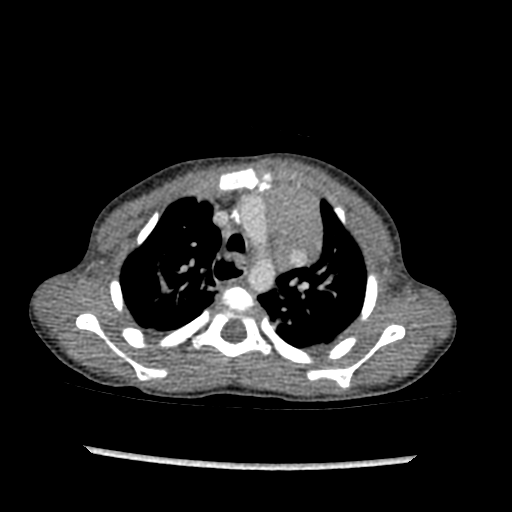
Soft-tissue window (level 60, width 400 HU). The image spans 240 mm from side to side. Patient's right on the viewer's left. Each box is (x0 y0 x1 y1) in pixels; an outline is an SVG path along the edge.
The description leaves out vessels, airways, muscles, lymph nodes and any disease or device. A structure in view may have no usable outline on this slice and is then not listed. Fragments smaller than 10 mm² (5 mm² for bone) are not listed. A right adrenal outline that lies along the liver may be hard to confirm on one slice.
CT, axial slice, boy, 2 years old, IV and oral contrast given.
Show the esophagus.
At (212 253 250 284).
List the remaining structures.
- Spinal canal: (221 319 246 343)
- Right lung: outline M186 198H192L198 204L207 203L211 207V222L219 231V247L211 262L196 271L200 276L197 288L211 293V301L192 319L177 327H146L136 319L126 302L120 280L122 269L128 258L148 239L167 208Z with a hole M156 256L171 286L190 280L177 307L165 296L156 305L152 302L159 289L154 265Z with a hole M192 256L196 258V266L192 270L180 275L171 271Z
- Left lung: outline M324 203L359 252L365 270L363 297L357 314L336 333L318 341L297 345L288 337L290 334L298 335L292 317L295 311L282 304L275 315H271L259 298L272 292L280 301L288 303L290 299L281 291L277 280L300 268L307 269L314 276H324L313 287L299 275L288 279L287 286L295 290L302 302L309 290L326 292L333 300L338 297L340 294L332 285L340 273L328 270L330 261L324 253Z
- Bones: outline M84 313H90L95 317L99 325V328L105 337L127 358L148 369L163 370L166 372V374L162 377H150L146 379H140L136 373L135 368L125 358L115 352L106 342L105 339L91 330L82 329L76 325V319L81 314Z; (110 281 122 309); (123 328 143 347); (137 214 157 243); outline M205 311L208 312L209 318L190 336L175 345H162V341L166 337L184 327Z; outline M218 314H223L226 316L228 314H232L227 317L228 318L219 333L220 337L224 341L231 344H237L243 341L247 337V331L243 320L245 318L252 319L255 322L261 338L270 346L269 352L265 354L258 349H254L235 356H228L210 344H202L199 347H195L193 340L208 329L215 316Z; (219 169 258 189); (223 287 252 309); outline M264 318L267 319L269 324L273 327V331L284 342L302 351L309 360L303 363L295 362L284 357L276 349L272 339L262 329L261 323Z; outline M392 324L400 325L403 327V336L376 349L352 372L349 379V385L346 387H342L334 379L328 377L322 376L311 380L308 378L307 375L311 371L345 369L356 364L364 358L375 346L382 336L384 330Z; (330 338 354 359); (336 209 345 221); (362 277 377 318)
- Skin surface: outline M275 152L301 154L331 164L363 185L387 211L397 230L408 269L447 300L455 319L449 346L426 373L398 391L349 401L300 403L239 396L178 399L96 383L72 370L50 351L32 324V297L42 283L78 261L98 216L113 199L148 176L180 162Z